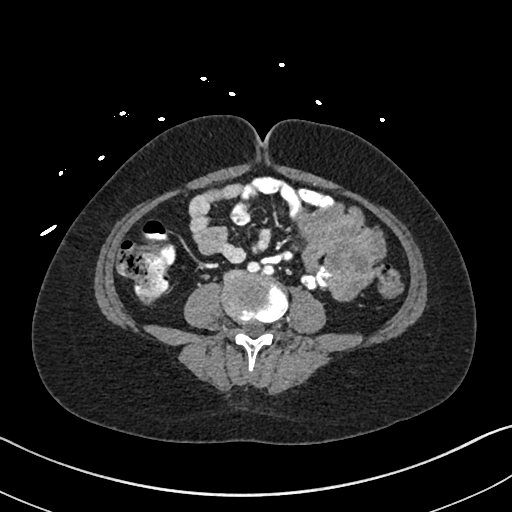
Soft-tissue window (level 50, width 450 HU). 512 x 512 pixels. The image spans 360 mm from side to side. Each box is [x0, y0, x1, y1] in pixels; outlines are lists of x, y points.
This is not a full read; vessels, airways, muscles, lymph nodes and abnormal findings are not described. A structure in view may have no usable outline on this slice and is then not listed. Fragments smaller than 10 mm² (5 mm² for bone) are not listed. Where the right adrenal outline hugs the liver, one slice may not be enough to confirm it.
Axial CT, 13-year-old boy, contrast given.
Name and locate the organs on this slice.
- Small intestine: outline 262,176 276,177 296,189 328,196 343,203 346,213 350,207 358,206 365,224 381,230 386,255 372,268 375,278 355,297 343,301 334,298 326,287 310,290 303,284 300,279 304,269 301,252 305,239 293,223 286,200 279,191 259,193 247,209 249,220 242,224 235,223 230,216 240,200 238,194 210,204 206,214 210,219 208,225 227,227 227,242 245,252 242,261 231,263 220,252 204,255 198,250 189,227 190,201 212,188 249,183; [251, 228, 270, 254]; outline 286,251 289,251 293,255 288,260 280,260 276,263 262,263 261,261 261,259 264,257 277,256
- Large intestine: outline 149,219 157,219 162,222 173,243 176,256 169,269 168,289 156,302 145,306 135,293 133,281 123,277 116,270 114,259 124,238 136,243 141,240 140,229; [374, 263, 403, 298]
- Skeleton: outline 239,333 244,334 253,340 267,333 271,334 272,336 271,343 262,345 257,351 255,355 253,368 251,370 248,368 247,350 243,345 236,343 235,340 235,337; outline 272,286 275,286 285,296 287,307 282,315 273,321 260,321 255,317 251,317 247,320 242,319 240,317 243,314 242,312 244,310 247,312 256,313 268,304 269,291
- Outer skin contour: outline 216,114 241,118 259,132 294,119 347,130 392,160 432,205 461,254 475,307 475,342 471,361 459,385 437,407 376,433 336,443 176,443 103,429 71,413 51,395 34,360 32,322 42,282 64,235 92,197 144,145 173,126